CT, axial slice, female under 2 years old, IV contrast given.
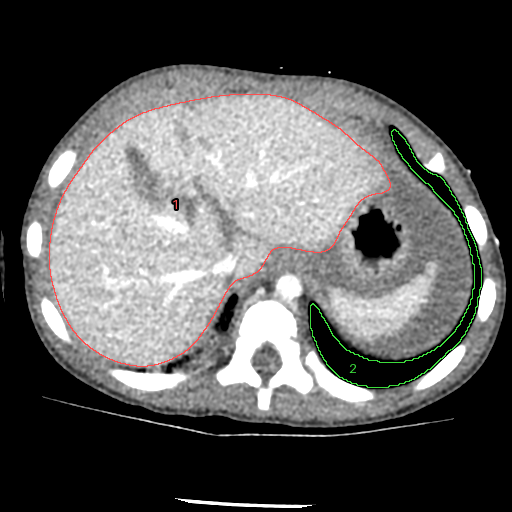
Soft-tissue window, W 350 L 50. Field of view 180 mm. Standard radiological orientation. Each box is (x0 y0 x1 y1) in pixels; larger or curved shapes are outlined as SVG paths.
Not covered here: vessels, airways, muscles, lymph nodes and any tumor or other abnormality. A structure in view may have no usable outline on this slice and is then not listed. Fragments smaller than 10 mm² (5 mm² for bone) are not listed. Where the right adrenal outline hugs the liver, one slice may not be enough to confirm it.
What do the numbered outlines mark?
1: liver
2: left lung
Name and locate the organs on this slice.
Spinal canal: (255 351 278 372). Right lung: (220 296 236 328). Left lung: outline M393 129L405 139L416 160L429 172L440 176L455 197L476 246L481 267V287L475 313L465 334L430 369L398 385L367 387L339 377L326 364L310 328L312 303L319 309L332 334L347 350L369 360L403 362L433 350L455 330L470 303L474 287L472 256L458 218L402 158L392 140Z. Heart: outline M346 118H356L374 122L384 128L393 146L395 156L394 163L390 164L385 162L358 142L344 128L342 121Z. Esophagus: (273 252 310 273). Liver: outline M229 94L281 96L315 112L378 160L390 187L358 203L329 249L321 252L290 247L273 249L257 272L236 280L229 287L206 328L183 353L147 366L109 359L76 335L56 299L49 269V242L60 199L92 150L126 120L154 108Z. Spleen: outline M433 260L438 270L427 298L409 321L394 334L373 340L358 339L338 323L329 304L328 293L331 288H341L365 298H380L398 289Z. Stomach at outline M372 197H388L396 203L410 236L412 248L404 266L393 276L380 281H362L342 265L338 257V245L344 228L359 206Z. Bones: (26 222 42 256); (41 298 69 341); (48 151 75 187); (112 370 185 390); outline M271 300L279 302L295 320L296 334L290 339L299 345V360L311 377L312 386L304 394L284 383L273 387L268 408L260 409L258 392L261 388L269 387L270 380L282 366L280 353L273 343L267 340L262 342L250 358V364L261 380L258 387L246 382L223 385L216 376L233 357L236 340L240 335V324L246 311L258 302Z; outline M311 351L315 354L318 361L331 374L348 384L367 390L371 393L372 397L361 402H351L332 395L320 386L316 379L314 371L306 363V356Z; outline M461 345L464 346V353L457 365L449 373L428 387L422 389L416 388L419 382L428 373L449 353Z; (425 153 444 172); (465 206 486 245); (478 279 496 320). Skin surface: outline M179 63L321 75L354 82L390 98L444 142L467 172L510 274L507 281L510 303L487 355L468 379L426 407L392 420L334 429H296L215 418L169 416L140 409L83 383L52 356L30 316L13 257L14 245L38 175L63 135L106 92L140 72Z.